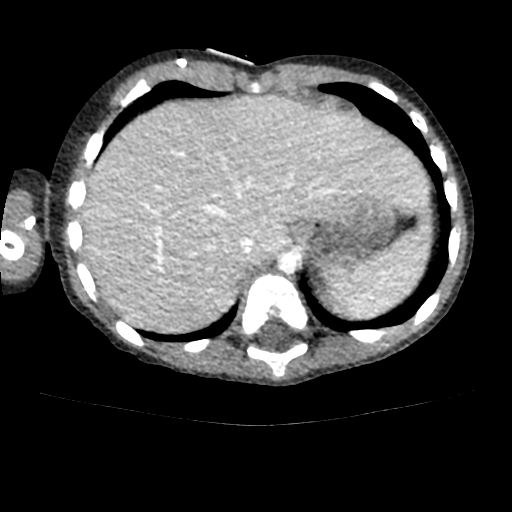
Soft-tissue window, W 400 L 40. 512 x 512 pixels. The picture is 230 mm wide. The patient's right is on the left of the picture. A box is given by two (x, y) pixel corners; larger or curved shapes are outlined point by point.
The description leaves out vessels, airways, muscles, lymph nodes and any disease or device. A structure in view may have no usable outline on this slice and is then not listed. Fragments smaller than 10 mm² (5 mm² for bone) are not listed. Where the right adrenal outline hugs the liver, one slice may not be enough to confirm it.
Pediatric CT, axial slice, male, 5 years old, contrast-enhanced.
On this slice:
The vertebral canal is at (259, 322)-(292, 351). Right lung: outline (170, 81) (183, 82) (214, 94) (203, 96) (167, 97) (147, 107) (137, 110) (118, 123) (116, 122) (119, 117) (139, 98) (148, 93) (155, 86) (162, 82); outline (232, 311) (233, 315) (227, 326) (215, 335) (201, 337) (197, 339) (181, 340) (164, 337) (159, 338) (154, 336) (159, 335) (164, 337) (177, 337) (185, 334) (198, 332) (208, 328); area 3.5 cm². Left lung: outline (305, 285) (313, 299) (324, 311) (330, 316) (342, 322) (346, 322) (352, 325) (347, 328) (336, 329) (322, 322) (316, 316) (308, 302) (307, 295) (305, 293); outline (338, 82) (368, 88) (401, 110) (419, 131) (431, 161) (439, 171) (440, 188) (449, 210) (449, 227) (446, 236) (447, 262) (435, 288) (413, 313) (400, 323) (367, 325) (405, 309) (422, 294) (430, 282) (438, 261) (444, 230) (439, 190) (420, 156) (401, 137) (363, 113) (353, 101) (323, 89) (324, 85); area 9.1 cm². Heart: (290, 92)-(357, 113); area 1.9 cm². Liver at outline (262, 95) (278, 96) (314, 110) (359, 116) (372, 122) (415, 156) (428, 178) (431, 193) (422, 197) (414, 214) (409, 217) (400, 215) (377, 197) (359, 196) (323, 217) (287, 221) (285, 242) (268, 255) (244, 265) (233, 300) (207, 325) (185, 332) (163, 333) (125, 320) (97, 287) (84, 250) (86, 193) (102, 153) (127, 126) (165, 104) (182, 100) (227, 101); area 101.9 cm². Spleen: outline (425, 197) (430, 200) (432, 214) (431, 241) (427, 261) (412, 290) (388, 310) (364, 319) (343, 317) (328, 308) (320, 294) (317, 264) (354, 266) (374, 258) (416, 224) (420, 204); area 13.2 cm². Stomach at outline (359, 198) (378, 200) (391, 210) (394, 227) (384, 247) (372, 257) (353, 264) (334, 264) (311, 256) (298, 241) (294, 227) (302, 222) (323, 219) (346, 203); area 9.5 cm². Bone: (0, 230)-(24, 260); (67, 221)-(82, 250); (68, 181)-(85, 208); (77, 264)-(95, 300); (84, 131)-(102, 165); (116, 321)-(143, 345); (121, 79)-(149, 105); (184, 339)-(208, 352); (242, 274)-(306, 333); outline (302, 343) (307, 346) (306, 350) (302, 354) (292, 358) (284, 366) (283, 374) (279, 376) (277, 376) (274, 373) (273, 369) (268, 363) (263, 360) (251, 357) (247, 352) (248, 348) (251, 346) (270, 353) (272, 352) (281, 354); (252, 83)-(259, 91); (350, 330)-(384, 342); (370, 82)-(397, 101); (410, 111)-(427, 132); (414, 294)-(438, 324); (430, 145)-(446, 170); (445, 180)-(457, 209); (449, 228)-(459, 264). Body surface (skin): outline (173, 49) (216, 50) (258, 62) (300, 55) (346, 56) (385, 68) (418, 95) (459, 159) (471, 195) (474, 225) (471, 254) (461, 285) (447, 311) (428, 331) (406, 347) (377, 361) (300, 383) (260, 385) (183, 373) (124, 351) (80, 313) (56, 275) (50, 271) (24, 290) (1, 289) (1, 206) (14, 179) (24, 171) (44, 168) (53, 160) (80, 108) (110, 76) (141, 56).